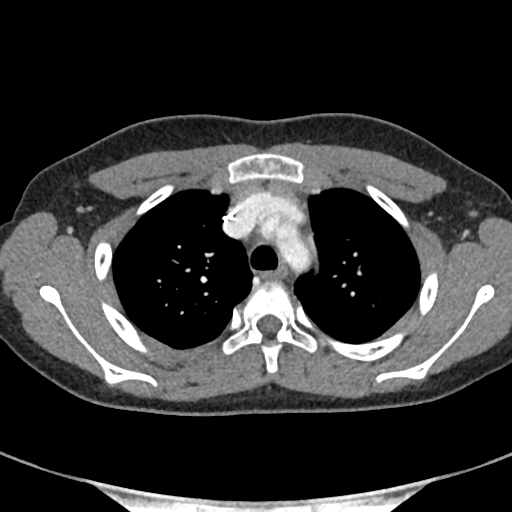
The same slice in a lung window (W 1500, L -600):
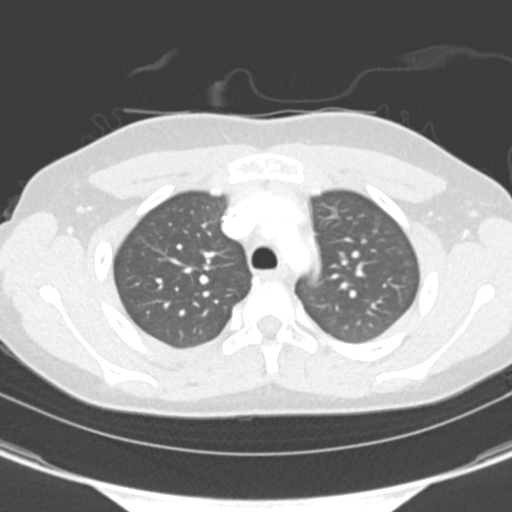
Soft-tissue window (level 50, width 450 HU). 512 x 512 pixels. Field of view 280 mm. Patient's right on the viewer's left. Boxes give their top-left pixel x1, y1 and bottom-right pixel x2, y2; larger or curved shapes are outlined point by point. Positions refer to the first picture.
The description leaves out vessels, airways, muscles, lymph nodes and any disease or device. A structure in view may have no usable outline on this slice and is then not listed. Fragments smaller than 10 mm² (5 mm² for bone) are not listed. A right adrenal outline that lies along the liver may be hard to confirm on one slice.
CT, axial slice, boy aged 13, with contrast.
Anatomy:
The right lung is at outline [189, 190, 225, 197, 227, 205, 221, 216, 221, 231, 243, 247, 242, 266, 251, 278, 251, 286, 232, 307, 231, 316, 218, 335, 190, 347, 174, 347, 147, 333, 132, 320, 114, 282, 114, 257, 145, 214, 174, 195] with a hole [204, 251, 216, 253, 210, 259, 208, 270, 203, 268]; 45.0 cm². The thymus is at outline [250, 181, 272, 181, 288, 186, 298, 192, 302, 199, 299, 203, 295, 203, 287, 197, 274, 192, 255, 191, 249, 193, 237, 202, 232, 202, 230, 200, 230, 196, 233, 189, 242, 182]; 2.7 cm². The spinal canal is at outline [266, 315, 275, 316, 280, 321, 280, 327, 278, 331, 271, 336, 263, 334, 258, 328, 258, 321]. The esophagus is at x1=259 y1=264 x2=288 y2=279. The left lung is at outline [335, 189, 357, 192, 387, 213, 405, 233, 419, 266, 419, 286, 410, 306, 380, 334, 358, 343, 337, 339, 321, 329, 294, 291, 301, 276, 311, 274, 315, 278, 320, 272, 310, 198]; 40.0 cm². Bones: outline [48, 285, 54, 288, 58, 293, 64, 311, 77, 332, 99, 356, 111, 364, 125, 370, 138, 372, 150, 376, 155, 380, 156, 385, 140, 379, 126, 379, 115, 383, 110, 383, 107, 381, 102, 366, 75, 335, 62, 313, 54, 304, 45, 300, 40, 295, 40, 288, 42, 286]; outline [101, 243, 108, 244, 111, 249, 110, 263, 106, 274, 102, 279, 100, 279, 97, 276, 94, 265, 95, 251]; outline [103, 303, 113, 308, 130, 323, 135, 330, 140, 342, 145, 348, 145, 351, 141, 351, 132, 347, 120, 337, 108, 321, 102, 307]; outline [164, 186, 172, 187, 170, 193, 153, 206, 141, 213, 138, 213, 137, 212, 140, 206, 151, 195]; outline [272, 285, 281, 287, 287, 295, 293, 310, 293, 322, 302, 332, 314, 339, 316, 348, 313, 351, 309, 351, 287, 341, 279, 341, 277, 333, 282, 327, 282, 322, 272, 313, 266, 313, 256, 322, 256, 327, 261, 334, 261, 339, 258, 343, 248, 343, 230, 353, 225, 353, 223, 349, 224, 343, 242, 330, 246, 324, 244, 321, 244, 309, 252, 296, 262, 287, 269, 291]; outline [258, 154, 283, 156, 299, 162, 302, 165, 302, 180, 297, 182, 279, 177, 249, 177, 233, 182, 229, 180, 229, 164, 241, 158]; x1=232 y1=309 x2=240 y2=328; x1=262 y1=345 x2=280 y2=372; x1=296 y1=307 x2=311 y2=327; outline [396, 334, 402, 335, 399, 343, 384, 355, 372, 360, 362, 360, 348, 357, 340, 353, 329, 341, 349, 345, 361, 345, 387, 339]; outline [368, 186, 377, 189, 390, 199, 403, 214, 406, 219, 407, 225, 401, 223, 382, 207, 371, 196, 367, 189]; outline [484, 285, 490, 285, 493, 288, 493, 295, 477, 308, 461, 333, 437, 357, 427, 369, 423, 377, 410, 378, 398, 376, 383, 379, 379, 382, 377, 381, 376, 378, 382, 373, 406, 370, 421, 364, 438, 352, 463, 325, 470, 313, 478, 290]; outline [433, 273, 436, 275, 437, 279, 436, 295, 432, 306, 423, 314, 420, 309, 420, 294, 424, 282]. Skin surface: outline [316, 112, 355, 112, 406, 128, 510, 192, 510, 366, 446, 397, 406, 407, 347, 413, 260, 412, 253, 415, 188, 417, 126, 411, 91, 403, 43, 377, 1, 343, 0, 225, 14, 211, 32, 179, 47, 166, 121, 128, 151, 118, 172, 114, 220, 114, 266, 121].